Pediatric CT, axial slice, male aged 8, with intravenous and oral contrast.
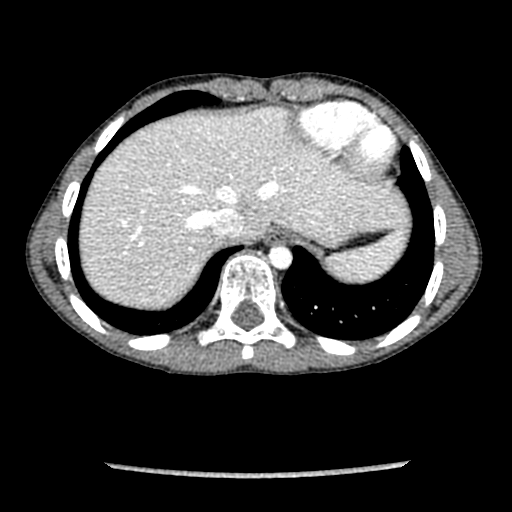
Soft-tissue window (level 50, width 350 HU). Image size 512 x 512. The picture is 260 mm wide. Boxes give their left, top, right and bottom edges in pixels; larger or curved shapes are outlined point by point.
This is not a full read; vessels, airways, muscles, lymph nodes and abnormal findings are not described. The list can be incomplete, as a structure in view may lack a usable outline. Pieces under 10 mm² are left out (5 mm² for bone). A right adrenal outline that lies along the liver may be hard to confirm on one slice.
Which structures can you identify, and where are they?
The right lung is at outline (78, 203) (77, 264) (85, 283) (96, 296) (104, 302) (126, 310) (154, 314) (167, 312) (193, 290) (208, 263) (218, 253) (227, 251) (219, 267) (213, 293) (203, 308) (187, 322) (176, 326) (169, 325) (166, 329) (154, 333) (128, 331) (98, 314) (86, 302) (76, 284) (68, 250) (70, 223); outline (190, 90) (208, 94) (212, 96) (214, 100) (210, 103) (195, 103) (180, 111) (163, 115) (148, 121) (125, 135) (102, 157) (100, 157) (102, 151) (116, 135) (116, 133) (134, 117) (167, 96) (177, 92) (186, 92); about 14.0 cm² on this slice. Liver at outline (272, 105) (288, 108) (299, 137) (314, 152) (363, 174) (391, 179) (407, 202) (411, 223) (366, 230) (336, 248) (326, 247) (274, 224) (252, 242) (231, 244) (215, 251) (185, 294) (165, 309) (134, 309) (99, 296) (90, 286) (81, 265) (79, 227) (91, 181) (114, 148) (142, 127) (179, 112); about 103.5 cm² on this slice. Spinal canal: left=233, top=301, right=260, bottom=329. The esophagus is at left=265, top=228, right=284, bottom=243. The left lung is at outline (404, 148) (409, 151) (423, 182) (433, 221) (433, 254) (425, 287) (410, 311) (384, 331) (355, 339) (319, 333) (299, 320) (282, 292) (282, 284) (294, 261) (294, 250) (296, 247) (304, 250) (324, 275) (349, 288) (369, 286) (396, 268) (407, 254) (414, 232) (412, 206) (398, 182) (402, 176); about 25.8 cm² on this slice. Heart at outline (331, 101) (353, 102) (368, 110) (395, 137) (395, 152) (381, 162) (355, 163) (334, 159) (314, 147) (302, 134) (300, 116) (310, 108); about 11.7 cm² on this slice. Spleen: outline (403, 226) (409, 226) (411, 229) (405, 246) (395, 263) (379, 277) (360, 283) (349, 283) (332, 277) (322, 263) (339, 252) (369, 246) (384, 238) (391, 231); about 6.8 cm² on this slice. The skeleton is at left=55, top=239, right=69, bottom=277; left=62, top=182, right=79, bottom=215; outline (72, 296) (80, 300) (97, 317) (99, 324) (104, 330) (103, 332) (94, 329) (82, 319) (71, 303) (70, 300); left=95, top=118, right=123, bottom=151; left=130, top=335, right=167, bottom=350; outline (243, 255) (258, 258) (269, 268) (275, 291) (273, 302) (275, 316) (294, 337) (290, 347) (269, 338) (261, 338) (251, 343) (233, 338) (217, 339) (203, 345) (200, 342) (200, 334) (210, 330) (220, 315) (222, 308) (220, 292) (226, 266) (234, 258) with a hole (244, 296) (255, 301) (265, 316) (265, 321) (261, 325) (248, 332) (234, 325) (230, 320) (230, 314); left=242, top=346, right=253, bottom=358; left=319, top=338, right=353, bottom=355; outline (414, 316) (418, 317) (418, 322) (407, 334) (390, 344) (384, 346) (381, 346) (379, 344) (386, 338) (391, 331) (409, 318); left=410, top=141, right=430, bottom=180; outline (438, 262) (442, 265) (442, 277) (437, 288) (437, 291) (432, 300) (427, 304) (425, 298) (426, 288) (434, 267); left=434, top=207, right=446, bottom=243. The outer skin contour is at outline (219, 72) (252, 76) (322, 72) (344, 76) (378, 91) (406, 116) (462, 198) (481, 245) (482, 262) (477, 282) (464, 303) (446, 322) (403, 351) (354, 369) (302, 375) (182, 375) (139, 365) (108, 353) (72, 329) (47, 305) (28, 271) (26, 241) (38, 209) (69, 158) (92, 132) (146, 88) (172, 78).